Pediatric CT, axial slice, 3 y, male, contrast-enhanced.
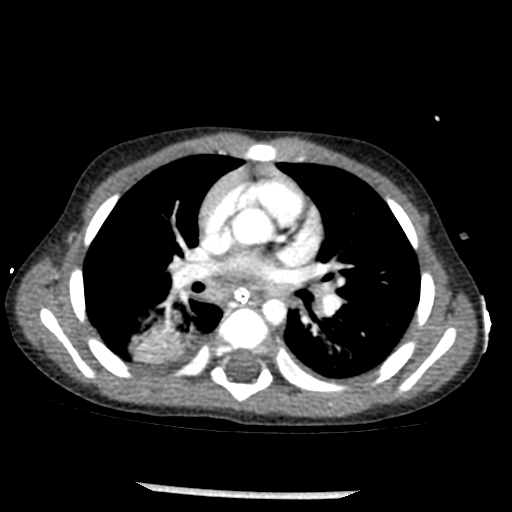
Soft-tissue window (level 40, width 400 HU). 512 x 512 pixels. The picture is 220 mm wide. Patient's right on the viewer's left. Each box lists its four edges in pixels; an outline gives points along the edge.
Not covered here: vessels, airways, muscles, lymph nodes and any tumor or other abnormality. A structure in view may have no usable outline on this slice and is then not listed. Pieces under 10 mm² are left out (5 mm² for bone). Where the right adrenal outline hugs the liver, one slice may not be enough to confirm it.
Anatomy:
| Organ or tissue | Where |
|---|---|
| Right lung | outline (204, 155) (227, 156) (241, 163) (220, 175) (203, 195) (195, 216) (197, 242) (193, 246) (186, 243) (176, 224) (179, 199) (173, 203) (168, 217) (161, 215) (169, 223) (181, 253) (173, 253) (163, 271) (169, 275) (165, 296) (134, 315) (133, 323) (121, 342) (125, 353) (121, 355) (106, 342) (88, 313) (84, 291) (84, 262) (88, 251) (116, 205) (140, 181) (173, 162); outline (193, 302) (199, 304) (210, 304) (216, 307) (221, 312) (221, 315) (213, 328) (207, 331) (200, 325) (199, 316) (192, 308) |
| Thymus | outline (258, 162) (266, 162) (271, 164) (282, 174) (255, 174) (243, 179) (223, 197) (205, 226) (203, 228) (200, 227) (200, 212) (204, 201) (212, 187) (221, 178) (234, 170) (247, 164) |
| Heart | outline (260, 176) (280, 176) (293, 182) (315, 206) (321, 223) (321, 242) (315, 256) (296, 271) (269, 279) (246, 278) (227, 270) (213, 257) (207, 242) (208, 225) (228, 194) (244, 181) |
| Spinal canal | outline (242, 350) (250, 352) (254, 355) (257, 360) (257, 371) (253, 376) (248, 378) (237, 378) (231, 374) (228, 368) (228, 361) (231, 355) (237, 351) |
| Esophagus | outline (238, 282) (247, 282) (255, 287) (257, 296) (253, 303) (249, 305) (240, 306) (233, 303) (230, 300) (228, 296) (228, 290) (231, 285) |
| Left lung | outline (281, 164) (328, 166) (364, 182) (385, 203) (415, 255) (419, 272) (417, 303) (395, 344) (370, 367) (361, 365) (358, 354) (338, 339) (335, 321) (342, 321) (335, 316) (349, 302) (339, 293) (348, 282) (344, 273) (356, 266) (341, 261) (338, 252) (326, 261) (320, 258) (320, 250) (327, 241) (320, 209) (298, 182) (279, 167); left=286, top=312, right=302, bottom=351 |
| Bones | outline (42, 309) (47, 309) (53, 315) (63, 334) (67, 338) (81, 360) (92, 371) (92, 377) (88, 377) (82, 372) (67, 348) (57, 336) (42, 322) (40, 317) (40, 312); outline (76, 270) (80, 271) (82, 278) (84, 299) (84, 316) (82, 320) (76, 315) (70, 299) (70, 278) (72, 273); outline (113, 196) (117, 196) (115, 203) (94, 236) (87, 244) (85, 242) (85, 236) (87, 228) (92, 218) (98, 209) (108, 199); outline (91, 339) (94, 339) (101, 343) (116, 356) (126, 367) (126, 370) (129, 375) (126, 377) (119, 376) (107, 369) (92, 352) (89, 345) (89, 341); left=179, top=346, right=208, bottom=374; outline (217, 367) (220, 367) (222, 369) (225, 378) (230, 383) (254, 384) (258, 380) (260, 374) (264, 369) (266, 369) (269, 372) (271, 376) (271, 381) (264, 388) (250, 394) (244, 399) (239, 400) (227, 388) (217, 383) (213, 379) (211, 373); outline (245, 309) (249, 309) (255, 312) (262, 319) (267, 328) (267, 332) (260, 342) (254, 347) (249, 348) (239, 346) (235, 348) (232, 347) (232, 345) (220, 334) (219, 330) (220, 327) (231, 316) (236, 312); left=246, top=145, right=275, bottom=160; outline (281, 348) (285, 351) (292, 362) (308, 375) (322, 382) (340, 386) (342, 388) (332, 391) (319, 391) (306, 389) (292, 383) (280, 370) (278, 364) (277, 357); outline (411, 342) (413, 344) (412, 352) (403, 365) (387, 379) (377, 382) (380, 376) (380, 370) (387, 359) (403, 345); outline (389, 199) (395, 202) (409, 218) (417, 238) (417, 245) (415, 247) (408, 238) (392, 211) (388, 203); outline (449, 328) (453, 328) (455, 331) (454, 340) (451, 345) (426, 368) (408, 389) (401, 390) (401, 385) (427, 359); outline (424, 274) (428, 274) (431, 277) (434, 286) (434, 297) (430, 312) (425, 321) (420, 325) (417, 312) (421, 295) (421, 281) (422, 276) |
| Skin surface | outline (201, 126) (346, 136) (381, 148) (407, 167) (429, 195) (487, 309) (488, 339) (471, 374) (435, 403) (394, 419) (329, 427) (265, 427) (117, 411) (70, 393) (40, 371) (18, 345) (6, 313) (4, 297) (14, 275) (54, 224) (82, 173) (101, 153) (133, 138) |